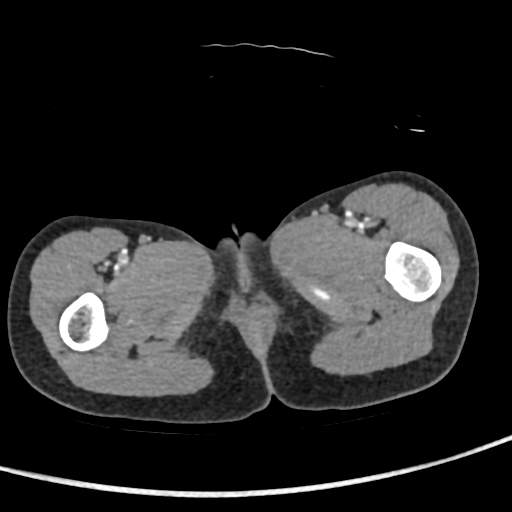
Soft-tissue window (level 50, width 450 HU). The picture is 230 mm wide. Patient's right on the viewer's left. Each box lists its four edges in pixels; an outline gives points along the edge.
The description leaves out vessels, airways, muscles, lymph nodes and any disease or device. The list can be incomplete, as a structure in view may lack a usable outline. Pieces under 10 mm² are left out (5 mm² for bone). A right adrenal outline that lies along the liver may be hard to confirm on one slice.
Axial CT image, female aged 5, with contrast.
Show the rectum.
At left=248, top=317, right=263, bottom=345.
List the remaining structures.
Right proximal femur: left=59, top=293, right=107, bottom=349
Left proximal femur: left=385, top=242, right=440, bottom=300
Skin surface: outline (394, 171) (414, 173) (439, 186) (465, 217) (477, 251) (477, 296) (463, 346) (448, 372) (431, 386) (400, 399) (361, 409) (314, 411) (272, 405) (234, 422) (176, 425) (97, 417) (71, 410) (36, 390) (18, 369) (5, 322) (10, 283) (26, 245) (52, 222) (69, 216) (145, 220) (171, 226) (205, 242) (215, 242) (240, 234) (265, 232) (314, 196) (375, 174)